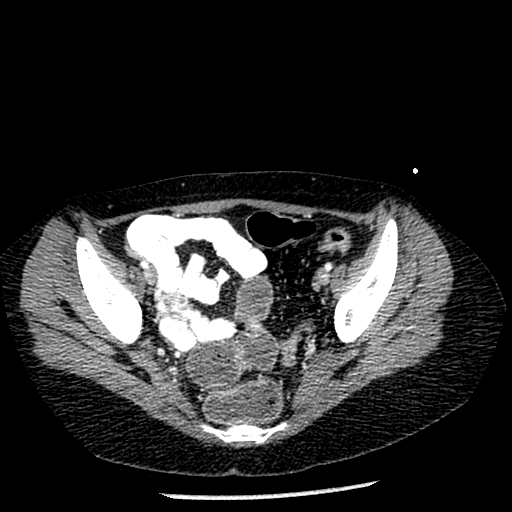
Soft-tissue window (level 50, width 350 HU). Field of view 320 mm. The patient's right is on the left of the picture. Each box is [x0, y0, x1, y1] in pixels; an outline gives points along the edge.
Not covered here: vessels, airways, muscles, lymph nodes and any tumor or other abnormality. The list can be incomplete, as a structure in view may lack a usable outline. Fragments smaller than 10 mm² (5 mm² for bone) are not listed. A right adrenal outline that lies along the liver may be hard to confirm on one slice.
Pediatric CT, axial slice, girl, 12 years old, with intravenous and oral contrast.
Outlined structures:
The large intestine is at [124, 241, 141, 261]; outline 253,275 267,277 272,285 271,307 261,324 271,335 284,338 305,318 314,320 317,328 301,336 295,367 285,367 278,360 269,372 242,373 229,388 203,388 189,376 185,367 186,356 198,342 225,340 239,331 235,318 236,295 240,284; [244, 209, 318, 249]; [318, 226, 351, 255]; 37.5 cm². Small intestine at outline 148,213 177,218 225,218 264,255 266,267 259,273 242,277 216,254 214,246 207,241 190,238 174,248 184,270 190,254 194,252 207,260 203,270 206,276 213,278 220,269 229,274 214,305 191,298 189,301 210,319 224,316 233,320 237,331 232,336 202,339 183,352 159,333 155,306 162,292 157,284 158,272 126,237 133,221; 39.1 cm². Rectum: outline 260,377 274,379 281,388 282,410 276,419 263,424 219,424 204,417 201,405 209,393 226,391 239,383; 12.0 cm². The bones are at outline 80,238 86,239 91,244 110,273 134,295 139,304 141,328 138,336 131,343 124,343 112,335 89,304 83,290 77,263 76,244; outline 283,423 285,423 285,426 282,429 273,432 262,442 256,442 255,440 227,442 214,433 205,431 202,427 206,426 213,428 215,430 227,431 234,426 251,425 262,430 267,430; outline 390,220 393,220 397,230 397,263 392,286 368,326 354,340 345,342 338,336 334,325 336,305 342,294 351,289 348,287 355,285 365,274 364,270 371,265 383,231. The skin surface is at outline 261,170 317,172 397,186 468,246 487,267 503,298 501,326 479,379 456,409 419,433 379,451 300,473 261,478 187,477 135,469 103,459 80,441 58,417 24,363 1,297 1,252 57,205 74,196 189,174.